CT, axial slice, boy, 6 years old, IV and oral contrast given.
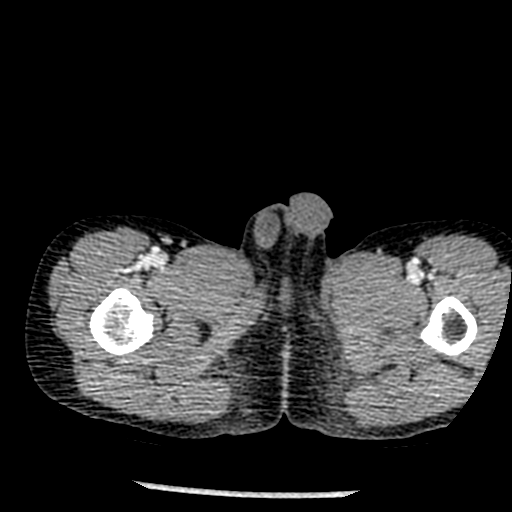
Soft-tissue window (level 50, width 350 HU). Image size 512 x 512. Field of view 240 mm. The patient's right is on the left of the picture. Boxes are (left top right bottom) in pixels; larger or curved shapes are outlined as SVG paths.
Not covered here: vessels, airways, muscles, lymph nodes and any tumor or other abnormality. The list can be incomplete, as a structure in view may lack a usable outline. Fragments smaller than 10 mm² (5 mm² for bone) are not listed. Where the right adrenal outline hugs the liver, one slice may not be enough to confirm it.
On this slice:
Gonads (testes): outline M266 211L275 212L278 215L280 225L276 240L270 246L262 247L258 245L254 239V227L258 216Z; (292 214 320 233)
Right proximal femur: outline M118 286L134 294L144 312L152 316L153 332L149 340L129 351L115 355L108 352L93 336L90 329V317L93 311Z
Left proximal femur: outline M445 297H452L458 300L471 313L477 325L475 337L470 345L462 352L454 355H450L429 345L423 340L421 335L436 304Z
Outer skin contour: outline M302 193L315 195L326 204L330 215L328 239L337 249L347 248L383 228L428 220H474L510 234V303L477 383L444 425L422 435L391 441L337 439L291 425H278L242 436L175 439L82 415L50 398L37 384L25 349L28 299L45 250L65 228L93 216H151L175 222L218 242H232L255 213Z